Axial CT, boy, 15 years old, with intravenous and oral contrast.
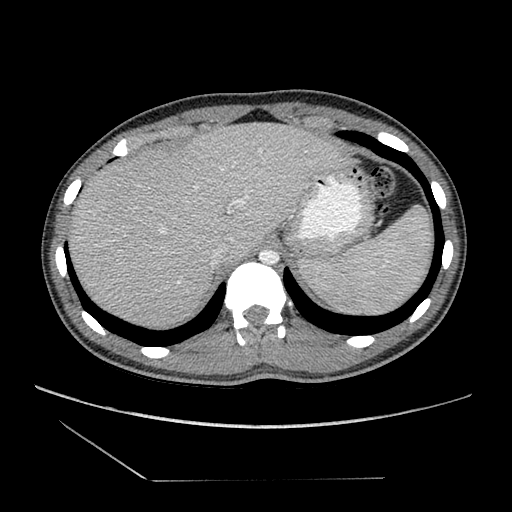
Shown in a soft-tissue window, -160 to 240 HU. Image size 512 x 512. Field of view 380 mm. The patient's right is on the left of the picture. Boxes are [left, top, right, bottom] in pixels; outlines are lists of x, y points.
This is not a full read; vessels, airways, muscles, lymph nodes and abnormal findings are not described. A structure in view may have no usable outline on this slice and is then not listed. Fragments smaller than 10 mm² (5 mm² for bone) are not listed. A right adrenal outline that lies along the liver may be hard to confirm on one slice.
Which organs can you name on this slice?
Liver, right lung, spinal canal, left lung, stomach, spleen and large intestine.
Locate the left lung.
Outline 345,131 370,136 381,144 406,154 414,162 429,185 439,211 443,233 441,262 427,295 398,323 374,333 356,335 335,333 309,321 298,310 286,289 285,271 288,270 302,292 323,310 342,316 383,316 404,305 423,285 434,258 436,231 430,202 421,183 413,174 396,161 379,155 365,145 342,137 340,133.
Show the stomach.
Outline 353,166 363,171 369,183 375,209 371,229 357,242 328,255 302,257 291,252 284,242 284,233 309,184 322,174.
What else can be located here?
Liver: outline 248,123 279,123 303,130 326,140 358,161 313,177 284,220 259,245 218,269 199,307 186,321 165,329 151,329 119,317 97,304 78,278 68,241 72,214 89,181 111,163 133,152 159,145 183,145 206,132
Right lung: outline 70,272 74,274 85,295 100,310 132,326 156,332 173,330 187,324 204,309 221,285 225,287 225,292 216,317 202,331 168,345 141,345 107,329 84,308 71,279
Spinal canal: outline 253,305 260,305 266,310 266,317 263,321 259,323 253,323 249,321 245,316 246,310
Spleen: outline 415,205 423,207 427,213 431,254 420,284 396,308 371,315 344,313 319,297 301,275 298,259 332,256 365,242
Large intestine: outline 377,165 387,166 392,170 395,176 395,191 391,197 389,211 385,215 381,215 377,211 378,200 372,193 369,180 370,170
Bones: outline 59,247 63,250 65,258 66,271 64,275 62,275 59,272 55,261 56,250; outline 77,179 80,181 79,189 73,200 67,204 64,202 64,195 68,187; outline 82,312 86,312 90,315 100,325 104,333 101,334 92,329 82,317; [113, 139, 127, 156]; outline 144,347 161,347 165,348 168,352 166,355 162,357 151,358 142,352 141,350; outline 248,262 266,265 279,277 286,298 279,313 282,318 279,323 266,323 265,319 269,309 255,303 242,312 248,324 245,327 234,327 232,310 226,306 225,302 228,280 236,268; [237, 334, 245, 345]; [277, 326, 285, 338]; outline 355,336 371,336 373,338 373,341 366,346 357,348 350,345 347,342 350,338; outline 381,132 385,132 400,139 407,146 407,151 402,151 383,143 378,139 378,134; outline 426,299 430,301 426,310 417,319 410,321 410,318 417,307; outline 432,182 436,182 440,186 445,195 446,203 444,207 441,207 434,197 431,187; outline 448,240 451,242 453,253 449,265 445,268 442,264 442,254 444,250 444,245
Skin surface: outline 274,90 330,92 373,106 409,129 438,159 457,192 466,238 461,279 443,318 422,341 394,360 360,375 323,383 259,379 225,387 182,385 122,371 93,355 76,340 58,315 42,268 46,215 64,175 101,137 141,112 201,94